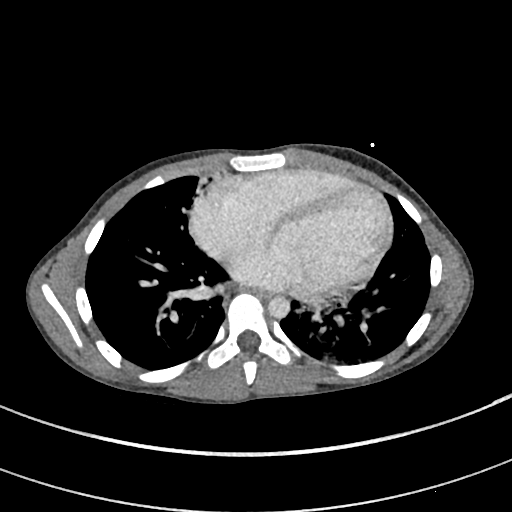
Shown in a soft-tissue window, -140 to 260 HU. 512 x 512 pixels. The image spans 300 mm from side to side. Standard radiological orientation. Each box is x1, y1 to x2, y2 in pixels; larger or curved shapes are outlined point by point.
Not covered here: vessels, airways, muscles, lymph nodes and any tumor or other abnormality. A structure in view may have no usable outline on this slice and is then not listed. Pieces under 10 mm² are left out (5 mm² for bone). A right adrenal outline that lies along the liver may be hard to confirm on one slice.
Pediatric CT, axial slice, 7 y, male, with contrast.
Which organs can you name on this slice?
Right lung, heart, spinal canal, esophagus and left lung.
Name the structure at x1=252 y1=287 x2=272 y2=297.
Esophagus.
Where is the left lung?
Outline [390, 197, 416, 224, 429, 254, 429, 291, 423, 309, 403, 339, 382, 355, 340, 356, 336, 353, 339, 339, 336, 335, 329, 349, 315, 356, 296, 344, 280, 323, 290, 314, 298, 318, 305, 316, 313, 327, 308, 336, 319, 340, 333, 329, 333, 324, 338, 328, 345, 326, 347, 317, 356, 312, 350, 309, 356, 296, 378, 293, 377, 287, 371, 290, 368, 285, 394, 241] with a hole [380, 305, 386, 309, 368, 321, 366, 337, 358, 327, 358, 311, 363, 307, 374, 309]; about 29.2 cm² on this slice.
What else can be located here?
Right lung: outline [185, 176, 197, 179, 189, 206, 181, 207, 187, 220, 187, 233, 197, 249, 216, 263, 226, 277, 209, 284, 203, 275, 199, 275, 197, 284, 191, 287, 166, 291, 163, 294, 165, 300, 157, 308, 155, 333, 160, 335, 160, 323, 167, 318, 173, 324, 180, 321, 178, 312, 172, 307, 175, 300, 199, 302, 218, 297, 223, 319, 204, 349, 174, 365, 149, 369, 126, 358, 101, 331, 86, 292, 86, 271, 106, 225, 116, 214, 141, 192] with a hole [143, 259, 159, 261, 169, 271, 161, 272] with a hole [154, 277, 159, 281, 157, 286, 141, 288, 137, 284, 138, 279]; about 58.2 cm² on this slice
Heart: outline [270, 170, 310, 170, 333, 174, 365, 184, 378, 192, 390, 212, 391, 237, 372, 270, 355, 283, 334, 291, 291, 292, 250, 281, 205, 252, 194, 236, 191, 223, 192, 212, 201, 196, 225, 178]; about 67.7 cm² on this slice
Spinal canal: outline [247, 330, 255, 332, 259, 336, 260, 340, 258, 346, 250, 351, 240, 348, 237, 343, 238, 336, 242, 332]
Skeleton: outline [44, 284, 48, 286, 67, 314, 80, 339, 80, 346, 76, 343, 61, 316, 46, 299, 42, 290, 42, 286]; outline [79, 288, 82, 288, 84, 290, 91, 310, 91, 316, 86, 323, 82, 319, 77, 309, 76, 292]; outline [100, 220, 103, 221, 103, 229, 96, 244, 88, 253, 85, 250, 85, 242, 92, 228]; outline [98, 341, 104, 341, 119, 354, 119, 367, 116, 367, 111, 364, 103, 356, 96, 344]; outline [185, 363, 186, 365, 178, 375, 165, 381, 148, 382, 140, 378, 142, 374, 156, 370, 171, 368]; x1=145 y1=176 x2=163 y2=187; outline [241, 294, 249, 294, 258, 300, 262, 308, 261, 315, 270, 337, 275, 342, 284, 346, 289, 354, 289, 361, 287, 363, 280, 363, 268, 354, 261, 352, 259, 350, 261, 343, 260, 336, 252, 329, 246, 328, 236, 338, 239, 351, 219, 366, 210, 367, 208, 364, 209, 355, 229, 335, 230, 323, 228, 310, 230, 304]; x1=215 y1=327 x2=223 y2=341; outline [271, 154, 281, 154, 285, 159, 284, 163, 279, 167, 253, 171, 242, 171, 237, 169, 231, 163, 231, 160, 233, 158, 239, 156, 263, 156]; x1=244 y1=361 x2=256 y2=383; outline [274, 322, 278, 324, 289, 341, 299, 352, 299, 355, 297, 355, 284, 341, 274, 333]; outline [376, 361, 380, 361, 383, 363, 380, 367, 371, 373, 355, 378, 344, 377, 340, 375, 335, 368, 335, 366, 351, 366]; x1=398 y1=195 x2=421 y2=222; outline [424, 314, 429, 314, 430, 316, 428, 324, 422, 334, 412, 344, 409, 345, 407, 341, 407, 336, 410, 330]; outline [435, 255, 439, 257, 442, 267, 440, 280, 436, 285, 433, 285, 430, 277, 430, 266, 432, 258]
Outer skin contour: outline [297, 143, 342, 146, 379, 160, 419, 195, 462, 247, 473, 276, 471, 299, 458, 326, 435, 353, 410, 369, 368, 385, 327, 393, 210, 405, 103, 385, 71, 367, 49, 346, 28, 310, 28, 279, 38, 262, 72, 230, 108, 188, 139, 167, 173, 154, 212, 148, 256, 150]